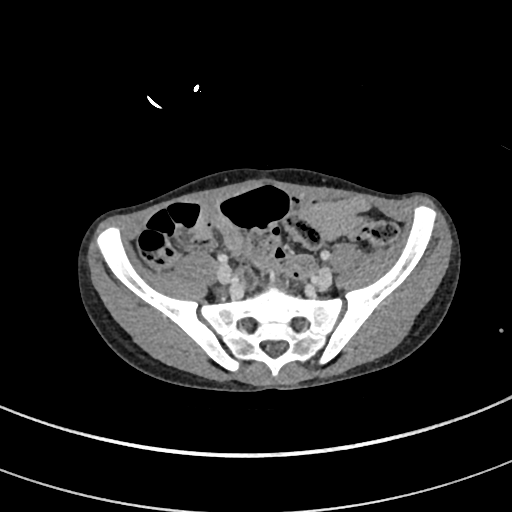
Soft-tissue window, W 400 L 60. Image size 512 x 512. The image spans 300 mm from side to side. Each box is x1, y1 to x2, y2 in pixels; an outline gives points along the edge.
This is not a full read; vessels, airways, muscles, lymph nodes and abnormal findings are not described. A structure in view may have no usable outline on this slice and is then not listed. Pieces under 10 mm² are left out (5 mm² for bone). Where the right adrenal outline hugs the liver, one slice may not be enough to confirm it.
Axial CT image, 7-year-old male, with contrast.
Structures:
Small intestine at outline [180, 200, 214, 205, 224, 220, 241, 233, 243, 248, 239, 255, 231, 254, 221, 232, 213, 226, 211, 230, 217, 244, 215, 247, 185, 251, 172, 266, 165, 269, 150, 266, 138, 250, 137, 236, 151, 214, 171, 202]; outline [293, 196, 304, 200, 319, 199, 326, 201, 358, 196, 366, 199, 371, 206, 367, 210, 357, 214, 354, 225, 346, 234, 333, 240, 328, 240, 324, 232, 317, 225, 294, 208, 292, 201]. The large intestine is at outline [262, 184, 274, 184, 285, 189, 290, 195, 292, 209, 317, 227, 323, 239, 319, 248, 310, 250, 280, 224, 279, 240, 283, 247, 290, 254, 313, 256, 317, 270, 307, 277, 293, 278, 284, 273, 265, 271, 252, 263, 250, 266, 257, 277, 257, 284, 249, 291, 236, 273, 245, 248, 245, 235, 223, 217, 217, 204, 224, 198]; x1=348 y1=216 x2=400 y2=246. The skeleton is at outline [112, 227, 119, 231, 128, 261, 147, 285, 162, 295, 184, 301, 194, 301, 197, 304, 196, 317, 213, 333, 227, 355, 238, 363, 237, 369, 228, 369, 214, 360, 174, 321, 142, 299, 117, 277, 108, 265, 97, 242, 99, 235]; outline [271, 288, 303, 300, 341, 301, 340, 310, 330, 331, 324, 336, 323, 344, 304, 360, 286, 362, 275, 375, 263, 361, 236, 357, 223, 336, 202, 314, 203, 306, 252, 299] with a hole [296, 315, 305, 316, 311, 322, 309, 330, 300, 334, 291, 330, 286, 324] with a hole [245, 316, 252, 316, 261, 324, 252, 335, 235, 328, 235, 322] with a hole [263, 339, 285, 339, 290, 347, 281, 356, 272, 359, 258, 346]; outline [420, 206, 429, 208, 435, 213, 431, 233, 421, 257, 403, 281, 373, 309, 344, 346, 329, 360, 321, 363, 320, 360, 330, 338, 347, 311, 346, 294, 371, 285, 395, 265, 407, 243, 415, 209]. The outer skin contour is at outline [240, 168, 312, 170, 381, 192, 416, 192, 437, 200, 448, 213, 457, 233, 460, 269, 449, 308, 427, 340, 400, 361, 371, 373, 313, 387, 264, 391, 214, 391, 176, 385, 136, 369, 116, 354, 93, 325, 80, 294, 78, 256, 88, 229, 109, 211, 156, 199, 210, 174].